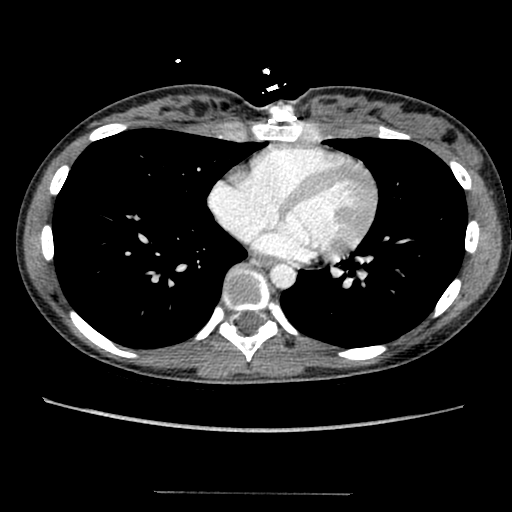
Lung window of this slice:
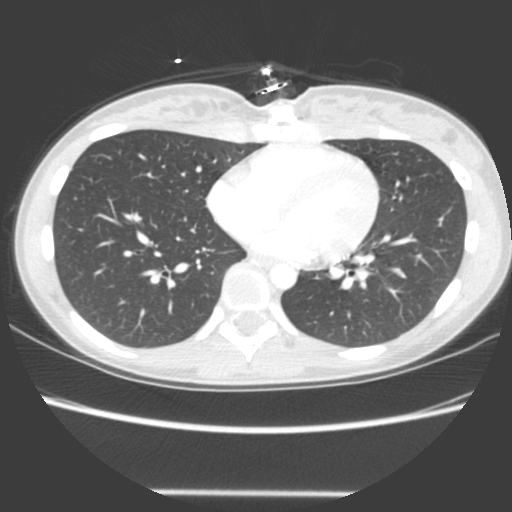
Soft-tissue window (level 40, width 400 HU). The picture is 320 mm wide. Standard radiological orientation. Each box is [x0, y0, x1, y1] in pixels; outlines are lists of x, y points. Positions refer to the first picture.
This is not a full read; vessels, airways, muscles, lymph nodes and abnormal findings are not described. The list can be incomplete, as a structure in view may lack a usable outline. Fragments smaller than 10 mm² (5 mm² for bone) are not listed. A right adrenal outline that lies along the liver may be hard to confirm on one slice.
Axial CT image, 16 y, female, with intravenous and oral contrast.
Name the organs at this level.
Vertebral canal, right lung, left lung, heart, esophagus, right breast and left breast.
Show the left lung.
Outline 361,138 406,140 434,154 451,171 463,191 467,221 463,255 457,272 431,310 416,325 393,339 345,347 301,331 284,312 280,297 296,283 302,270 326,269 333,280 341,279 340,286 344,290 348,290 355,281 362,288 366,286 370,275 367,268 374,255 356,252 374,223 380,189 369,167 359,157 329,143 331,140 with a hole 410,234 416,240 414,242 396,246 391,243 with a hole 393,267 398,267 406,276 399,276; [345, 260, 356, 271]; area 82.0 cm².
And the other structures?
- Vertebral canal: [236, 311, 260, 332]
- Right lung: outline 131,130 168,130 236,144 254,142 260,145 232,165 211,186 205,197 205,207 213,221 245,251 245,256 231,264 223,274 219,298 207,320 182,341 158,347 124,345 93,327 64,294 54,262 52,222 56,199 74,163 94,142 with a hole 125,213 137,213 141,219 134,222 with a hole 138,231 153,243 150,246 143,244 137,238 with a hole 182,261 188,264 188,268 178,274 173,269 with a hole 149,269 162,272 156,284 143,274 with a hole 167,276 176,283 172,288 167,286; area 122.6 cm²
- Heart: outline 285,143 316,144 341,151 359,160 373,178 377,195 372,219 357,245 334,263 305,265 255,251 223,228 210,211 208,195 222,176 256,152; area 61.4 cm²
- Esophagus: [254, 253, 276, 266]
- Right breast: outline 177,85 205,85 228,90 245,102 248,111 243,117 230,121 178,122 134,119 92,128 84,127 87,118 112,104 138,94; area 17.7 cm²
- Left breast: outline 340,86 405,96 442,110 476,138 487,156 487,166 484,169 476,168 445,146 406,129 381,123 321,119 302,109 300,100 307,92; area 23.8 cm²
- Bone: [41, 226, 53, 259]; outline 62,166 66,166 68,168 67,175 57,193 54,194 50,191 49,188 51,180 55,173; outline 72,312 75,313 90,327 106,338 116,348 135,355 133,357 121,356 105,350 95,344 76,327 71,318; outline 108,124 120,124 125,127 124,129 111,135 94,140 90,139 90,135 93,131; outline 218,307 221,309 223,313 222,318 204,338 197,339 198,334 209,322 216,308; outline 269,320 275,323 277,331 260,344 249,360 246,359 245,355 240,349 220,333 220,326 224,322 226,322 234,326 236,330 235,332 239,336 251,337 255,335 258,332 259,328; outline 252,272 260,275 265,281 269,296 267,304 264,307 256,310 236,309 235,308 239,305 257,304 261,300 262,296 260,291 260,281 251,273; [253, 122, 302, 141]; outline 271,303 278,306 285,319 296,331 296,333 293,334 287,331 278,321 269,307; [339, 346, 384, 360]; [379, 126, 408, 138]; outline 455,280 458,280 460,282 460,288 457,295 441,313 435,315 436,305 438,301 450,284; outline 451,162 458,163 467,172 471,180 471,185 469,188 463,187 458,181 450,165; [465, 221, 479, 252]
- Body surface (skin): outline 178,84 224,88 255,104 292,98 324,86 359,86 404,94 442,109 476,137 495,167 510,214 510,270 487,303 451,338 409,363 376,373 325,381 213,385 144,377 87,356 45,319 22,281 16,257 16,226 24,194 46,156 83,120 128,96